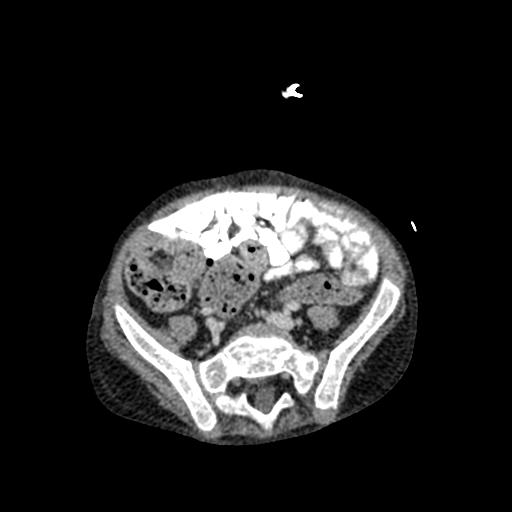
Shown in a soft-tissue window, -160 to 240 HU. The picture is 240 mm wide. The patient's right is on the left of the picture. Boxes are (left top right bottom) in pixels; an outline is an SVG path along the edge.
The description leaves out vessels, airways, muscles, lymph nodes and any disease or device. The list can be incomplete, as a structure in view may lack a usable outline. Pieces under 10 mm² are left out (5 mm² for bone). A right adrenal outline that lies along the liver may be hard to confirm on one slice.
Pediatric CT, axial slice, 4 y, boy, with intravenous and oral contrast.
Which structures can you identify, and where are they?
Small intestine: outline M226 191L306 197L324 208L357 220L371 235L377 250L375 279L365 285L343 283L344 271L331 268L316 244L307 245L305 250L320 260L319 267L272 281L263 279L271 266L268 249L253 237L242 239L231 251L216 259L205 255L198 242L179 236L164 240L150 256L128 249L132 236L144 226Z. The large intestine is at outline M172 238L196 243L203 256L215 262L228 254L236 255L246 240L256 241L266 249L268 266L261 272V284L242 304L236 316L224 319L212 309L202 307L196 288L191 290L184 306L168 312L153 311L134 294L125 277L126 258L131 254L138 255L157 268L170 272L175 259L166 251L164 244Z; outline M320 272H331L343 286L362 291V296L355 303L343 305L305 303L299 301L295 297L286 299L281 303L276 299L275 296L278 292L295 281L302 277Z. Bones at outline M116 306L121 307L162 347L191 364L195 381L215 416V423L210 429H202L198 425L182 396L168 377L132 345L118 320Z; outline M243 336L281 338L293 349L313 356L318 362V367L307 390L301 393L295 387L292 375L285 370L255 377L237 375L225 382L223 391L210 392L206 389L200 377V364L210 360Z; outline M285 393L289 395L293 401V404L287 407H282L270 422V425L267 427L248 411L244 414L240 413L238 415L233 413L230 415L226 413L222 408H220L216 403L217 398L222 395L227 396L231 400L236 401L243 394L245 395V400L249 406L263 414H268Z; outline M385 279L399 291L393 309L347 363L339 384L335 407L332 405L325 408L316 406V390L324 376L330 353L350 336L365 319L378 297Z. Skin surface: outline M247 169L278 170L340 192L370 210L395 235L409 260L417 296L415 341L406 369L389 391L367 407L316 431L262 444L208 443L114 413L101 402L92 386L86 357V335L94 298L118 237L147 204L168 189L191 180Z.